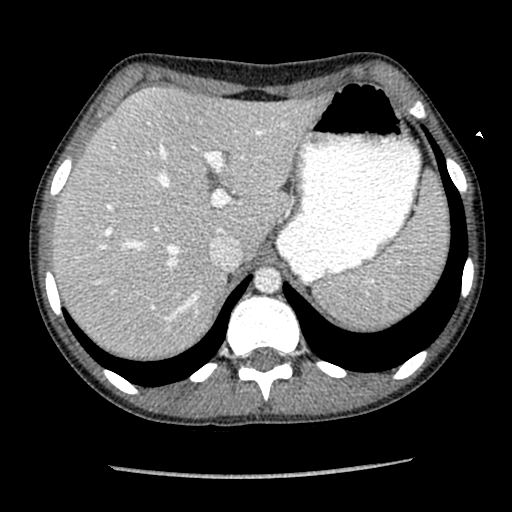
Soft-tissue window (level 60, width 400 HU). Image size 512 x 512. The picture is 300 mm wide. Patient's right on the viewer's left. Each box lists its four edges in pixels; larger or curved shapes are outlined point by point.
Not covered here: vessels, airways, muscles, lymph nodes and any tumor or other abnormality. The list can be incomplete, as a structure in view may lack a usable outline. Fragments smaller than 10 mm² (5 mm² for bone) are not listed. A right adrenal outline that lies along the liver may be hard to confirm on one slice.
CT, axial slice, 14-year-old male.
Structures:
Spinal canal: left=247, top=346, right=280, bottom=371
Right lung: outline (244, 281) (246, 282) (245, 288) (229, 312) (225, 334) (215, 352) (186, 377) (169, 383) (140, 385) (105, 367) (86, 350) (69, 325) (70, 320) (93, 344) (115, 358) (131, 362) (168, 360) (182, 354) (202, 340) (214, 325) (229, 296)
Left lung: outline (435, 146) (443, 156) (447, 175) (459, 195) (467, 240) (459, 294) (449, 318) (428, 345) (386, 369) (358, 371) (323, 359) (306, 339) (296, 310) (284, 292) (286, 285) (336, 328) (354, 334) (376, 334) (413, 314) (432, 295) (442, 278) (452, 244) (452, 219)
Liver: outline (156, 86) (258, 103) (282, 102) (321, 90) (331, 91) (297, 144) (291, 170) (280, 186) (290, 197) (289, 207) (254, 255) (229, 277) (207, 331) (190, 347) (169, 357) (134, 360) (100, 347) (68, 311) (56, 280) (53, 236) (64, 190) (92, 137) (130, 96)
Spleen: outline (427, 169) (435, 174) (441, 187) (447, 220) (447, 248) (436, 283) (411, 311) (388, 327) (376, 331) (346, 327) (317, 302) (311, 288) (366, 266) (389, 248) (417, 209) (422, 177)
Stomach: outline (353, 81) (375, 82) (398, 103) (421, 155) (415, 199) (403, 226) (376, 256) (360, 265) (305, 284) (278, 253) (276, 238) (298, 206) (296, 174) (300, 146) (337, 89)
Bones: left=46, top=273, right=60, bottom=313; outline (65, 160) (70, 161) (70, 171) (62, 188) (58, 192) (52, 193) (52, 181) (58, 168); outline (105, 370) (113, 372) (123, 378) (134, 387) (136, 392) (127, 393) (122, 391) (106, 377) (104, 373); left=190, top=363, right=216, bottom=381; outline (252, 297) (277, 300) (290, 309) (299, 333) (297, 343) (290, 352) (281, 353) (268, 345) (256, 347) (246, 355) (238, 355) (234, 352) (228, 341) (228, 329) (232, 314) (241, 302); outline (284, 364) (287, 364) (291, 369) (291, 375) (288, 378) (276, 378) (273, 380) (270, 385) (269, 393) (266, 399) (264, 398) (262, 391) (255, 380) (242, 380) (239, 376) (239, 371) (243, 367) (253, 368) (260, 372) (266, 372) (273, 369) (276, 366); left=317, top=361, right=345, bottom=378; outline (421, 352) (426, 353) (424, 360) (412, 373) (404, 378) (397, 379) (394, 377) (405, 362); left=410, top=102, right=424, bottom=117; outline (449, 159) (456, 163) (463, 173) (466, 184) (466, 187) (463, 191) (461, 191) (456, 186) (450, 176) (447, 166) (447, 162); left=462, top=259, right=473, bottom=295
Skin surface: outline (347, 52) (376, 52) (399, 63) (434, 104) (475, 172) (485, 232) (483, 282) (473, 315) (453, 351) (430, 378) (400, 400) (364, 415) (332, 421) (233, 427) (171, 425) (143, 419) (105, 399) (73, 369) (50, 336) (36, 302) (29, 260) (30, 218) (38, 184) (52, 154) (81, 108) (110, 69) (134, 54) (162, 53) (278, 63)